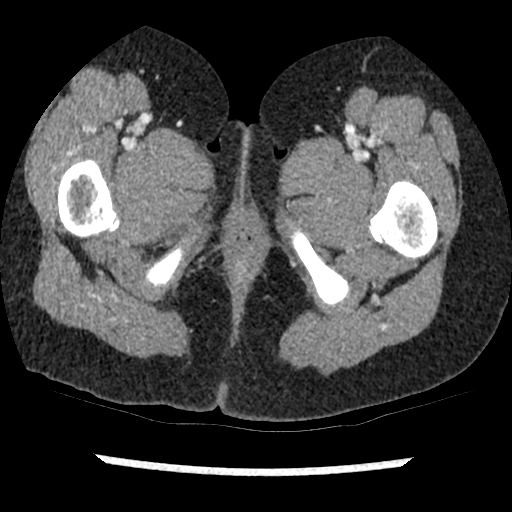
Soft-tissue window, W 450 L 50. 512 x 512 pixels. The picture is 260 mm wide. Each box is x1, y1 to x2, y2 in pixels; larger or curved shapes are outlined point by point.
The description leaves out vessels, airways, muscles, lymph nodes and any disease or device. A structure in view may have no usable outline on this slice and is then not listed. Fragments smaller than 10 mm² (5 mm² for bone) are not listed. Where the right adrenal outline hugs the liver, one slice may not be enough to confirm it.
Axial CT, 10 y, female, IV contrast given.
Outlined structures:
| Organ or tissue | Where |
|---|---|
| Right proximal femur | outline [84, 158, 94, 159, 97, 162, 120, 223, 114, 229, 80, 237, 70, 233, 62, 225, 58, 214, 57, 194, 65, 170] |
| Rectum | x1=231 y1=224 x2=255 y2=248 |
| Left proximal femur | outline [399, 180, 417, 185, 427, 196, 436, 216, 438, 233, 435, 242, 430, 251, 419, 258, 409, 257, 377, 242, 369, 230, 370, 220, 382, 205, 389, 188] |
| Other bones | outline [178, 248, 181, 251, 181, 256, 171, 277, 165, 283, 155, 285, 146, 277, 149, 270, 156, 263]; outline [298, 231, 307, 238, 319, 258, 347, 282, 348, 291, 341, 300, 333, 304, 328, 304, 318, 295, 313, 280, 293, 244, 292, 236] |
| Skin surface | outline [143, 29, 159, 30, 196, 50, 219, 77, 231, 109, 241, 118, 248, 118, 256, 112, 271, 84, 291, 64, 321, 48, 357, 38, 381, 37, 394, 42, 424, 64, 447, 87, 479, 133, 510, 211, 510, 299, 492, 337, 470, 365, 432, 389, 394, 402, 313, 421, 262, 423, 211, 411, 117, 404, 48, 379, 26, 364, 1, 300, 1, 211, 18, 162, 36, 125, 62, 89, 106, 49] |